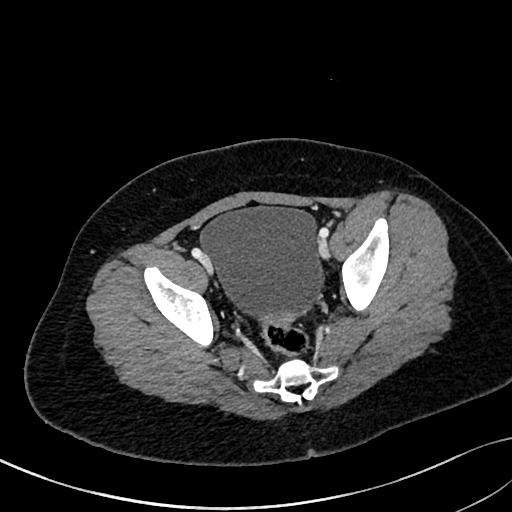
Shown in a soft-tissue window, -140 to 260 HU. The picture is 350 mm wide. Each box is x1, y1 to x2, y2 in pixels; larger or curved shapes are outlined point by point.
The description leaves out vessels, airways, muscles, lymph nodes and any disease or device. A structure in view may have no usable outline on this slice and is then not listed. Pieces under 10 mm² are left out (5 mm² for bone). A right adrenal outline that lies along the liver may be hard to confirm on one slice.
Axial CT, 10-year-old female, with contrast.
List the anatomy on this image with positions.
- Urinary bladder: outline [251, 206, 300, 208, 316, 220, 315, 247, 322, 286, 314, 300, 299, 310, 268, 316, 246, 313, 226, 292, 211, 257, 200, 243, 201, 230, 213, 219, 225, 212]; 49.9 cm²
- Rectum: x1=263 y1=324 x2=309 y2=355; 5.3 cm²
- Uterus and cervix: outline [298, 313, 300, 313, 300, 316, 290, 324, 268, 320, 269, 318]; 1.0 cm²
- Bones: outline [148, 267, 156, 267, 174, 284, 193, 291, 203, 298, 208, 308, 213, 328, 212, 339, 207, 345, 202, 345, 193, 340, 158, 309, 144, 279, 144, 272]; outline [292, 360, 300, 360, 309, 367, 315, 369, 335, 367, 337, 369, 337, 375, 334, 378, 321, 383, 317, 387, 317, 391, 311, 399, 307, 399, 303, 396, 303, 393, 312, 384, 310, 381, 286, 385, 284, 389, 291, 394, 298, 395, 300, 397, 300, 403, 296, 400, 292, 402, 285, 401, 276, 392, 257, 391, 255, 389, 255, 381, 270, 381, 277, 375, 278, 370, 283, 364]; outline [380, 218, 383, 218, 387, 223, 387, 265, 371, 301, 363, 309, 357, 310, 350, 303, 346, 294, 342, 277, 342, 266, 365, 241, 374, 224]
- Skin surface: outline [268, 138, 317, 140, 399, 160, 467, 208, 510, 250, 510, 384, 393, 429, 355, 449, 329, 457, 269, 467, 213, 469, 149, 463, 90, 445, 46, 423, 34, 410, 26, 393, 26, 353, 74, 240, 89, 217, 118, 189, 158, 164, 194, 152]